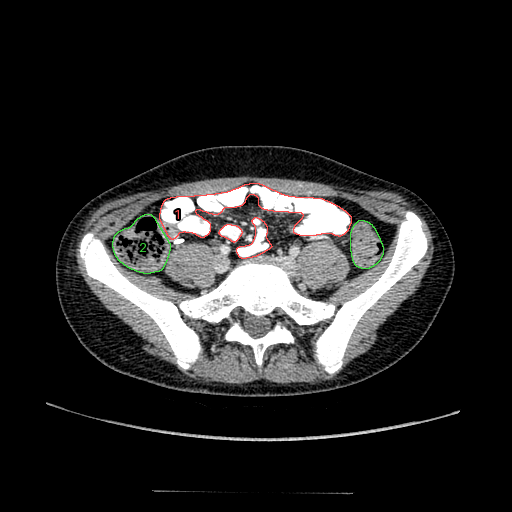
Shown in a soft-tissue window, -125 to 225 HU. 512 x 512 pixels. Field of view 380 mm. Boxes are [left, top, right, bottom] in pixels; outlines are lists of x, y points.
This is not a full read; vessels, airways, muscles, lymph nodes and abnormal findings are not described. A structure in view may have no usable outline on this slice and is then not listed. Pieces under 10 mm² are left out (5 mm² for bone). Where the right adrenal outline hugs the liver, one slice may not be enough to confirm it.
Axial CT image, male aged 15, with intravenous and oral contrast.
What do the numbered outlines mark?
1: small intestine
2: large intestine
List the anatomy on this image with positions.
| Label | Position |
|---|---|
| Large intestine | outline 144,214 151,214 155,218 170,243 169,254 163,268 150,273 139,272 124,265 115,256 112,247 114,235 118,231 129,227 137,218; [350, 220, 383, 268]; 21.0 cm² |
| Small intestine | outline 249,183 259,183 289,196 327,200 351,216 349,228 340,236 331,233 296,234 293,228 303,215 300,212 263,209 258,205 258,198 250,194 242,205 225,207 218,214 197,209 196,213 210,223 210,231 204,237 184,231 173,239 167,235 159,219 160,208 165,199 226,192; [218, 224, 242, 242]; outline 254,217 261,219 266,224 266,237 272,246 256,256 241,258 238,256 236,248 239,246 248,245 252,242 255,235 255,227 251,220; 35.1 cm² |
| Bones | outline 89,233 101,243 110,261 128,281 158,299 171,302 177,308 182,321 197,336 199,344 197,357 193,361 186,362 189,365 187,368 183,368 177,362 178,358 163,332 147,313 103,282 88,275 85,261 80,255 80,246 83,238; outline 248,263 280,268 298,294 315,302 331,304 334,306 333,314 311,324 299,324 278,306 257,315 240,305 216,322 201,316 193,317 180,308 182,302 208,294 236,268; outline 235,324 237,324 244,332 253,339 262,338 269,332 273,331 276,326 279,326 282,329 284,328 287,330 293,338 293,340 287,343 278,342 270,344 263,352 261,363 258,364 256,362 254,349 251,345 243,344 236,340 226,339 226,334; outline 408,212 416,215 421,222 421,230 427,246 425,253 364,312 351,333 341,358 341,365 330,373 318,358 317,342 342,306 371,287 386,270 397,245 400,227 407,220 |
| Skin surface | outline 220,146 284,146 313,152 397,184 414,193 431,209 451,245 453,277 429,329 405,356 379,373 346,387 306,395 247,398 159,387 108,367 84,347 64,316 56,289 58,250 74,216 103,192 151,168 189,152 |